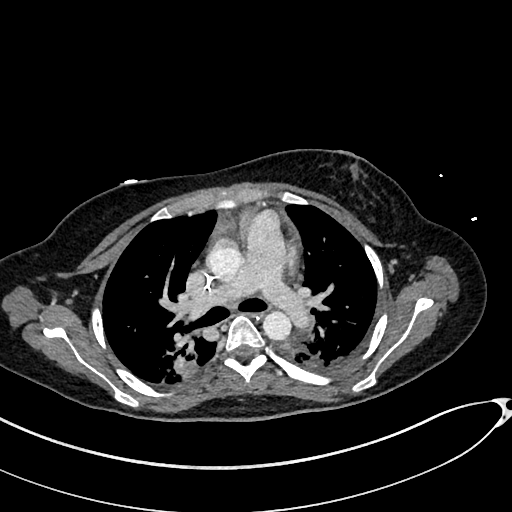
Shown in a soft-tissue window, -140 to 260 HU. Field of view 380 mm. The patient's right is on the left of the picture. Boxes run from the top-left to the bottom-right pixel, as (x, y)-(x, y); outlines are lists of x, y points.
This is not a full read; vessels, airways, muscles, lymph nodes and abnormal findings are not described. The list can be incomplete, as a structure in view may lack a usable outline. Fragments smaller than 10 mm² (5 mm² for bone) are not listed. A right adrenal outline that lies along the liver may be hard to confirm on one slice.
Transverse CT slice, girl aged 15, with contrast.
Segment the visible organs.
[{"structure": "right lung", "location": ["outline (211, 210) (216, 215) (215, 223) (189, 268) (185, 288) (172, 300) (168, 296) (168, 274) (157, 302) (173, 315) (168, 327) (179, 321) (191, 324) (218, 306) (224, 308) (228, 315) (210, 325) (175, 332) (172, 348) (165, 351) (172, 358) (167, 371) (172, 373) (173, 381) (167, 382) (163, 378) (157, 382) (149, 381) (128, 368) (108, 341) (102, 310) (106, 284) (122, 253) (149, 224)", "(195, 338)-(215, 364)"]},
{"structure": "thymus", "location": ["outline (225, 211) (230, 211) (233, 214) (237, 226) (233, 230) (213, 238) (211, 236) (216, 226) (218, 218)"]},
{"structure": "spinal canal", "location": ["(234, 344)-(254, 363)"]},
{"structure": "esophagus", "location": ["(250, 313)-(264, 325)"]},
{"structure": "left lung", "location": ["outline (293, 205) (313, 206) (343, 227) (362, 248) (375, 277) (375, 306) (363, 336) (346, 353) (327, 361) (320, 349) (313, 352) (309, 346) (326, 336) (327, 328) (319, 323) (317, 315) (331, 310) (323, 302) (335, 284) (332, 281) (314, 293) (304, 283) (306, 250) (300, 231) (287, 211)"]},
{"structure": "left breast", "location": ["outline (332, 155) (353, 158) (377, 177) (400, 208) (402, 217) (397, 225) (382, 228) (371, 224) (334, 197) (322, 185) (316, 166) (321, 158)"]},
{"structure": "bones", "location": ["outline (55, 327) (61, 327) (64, 330) (72, 346) (79, 356) (89, 366) (102, 374) (120, 391) (134, 399) (137, 402) (137, 405) (130, 405) (117, 400) (115, 397) (115, 391) (111, 385) (103, 377) (79, 361) (70, 345) (62, 337) (49, 338) (44, 334) (44, 328) (53, 329)", "outline (96, 309) (99, 311) (101, 317) (102, 333) (105, 347) (101, 346) (93, 331) (92, 316)", "outline (119, 369) (130, 373) (155, 392) (163, 395) (150, 396) (136, 391) (119, 376) (117, 372) (117, 370)", "(152, 208)-(170, 220)", "(219, 201)-(234, 207)", "outline (262, 354) (265, 356) (266, 360) (250, 376) (248, 382) (239, 372) (227, 366) (224, 363) (224, 361) (228, 358) (232, 358) (240, 365) (248, 366) (254, 358)", "(226, 316)-(263, 350)", "outline (266, 348) (276, 356) (287, 362) (307, 372) (326, 378) (328, 381) (324, 384) (315, 384) (291, 377) (271, 357) (270, 354) (266, 351)", "(282, 192)-(306, 203)", "outline (420, 298) (430, 299) (433, 301) (433, 303) (428, 308) (420, 311) (415, 316) (405, 338) (379, 364) (374, 373) (375, 382) (368, 387) (356, 391) (354, 390) (353, 387) (370, 375) (380, 359) (405, 333) (412, 320) (415, 304)", "outline (384, 315) (386, 316) (386, 325) (381, 339) (375, 349) (365, 358) (363, 356) (369, 349) (376, 324)", "outline (366, 246) (368, 246) (377, 256) (381, 265) (383, 277) (381, 285) (378, 281) (372, 263) (366, 253)"]},
{"structure": "skin surface", "location": ["outline (297, 149) (342, 150) (363, 158) (395, 181) (423, 216) (460, 236) (472, 249) (485, 278) (485, 306) (471, 334) (449, 357) (414, 380) (368, 401) (341, 409) (298, 413) (265, 421) (134, 419) (80, 405) (0, 366) (2, 257) (41, 241) (77, 206) (123, 182) (202, 174)"]}]